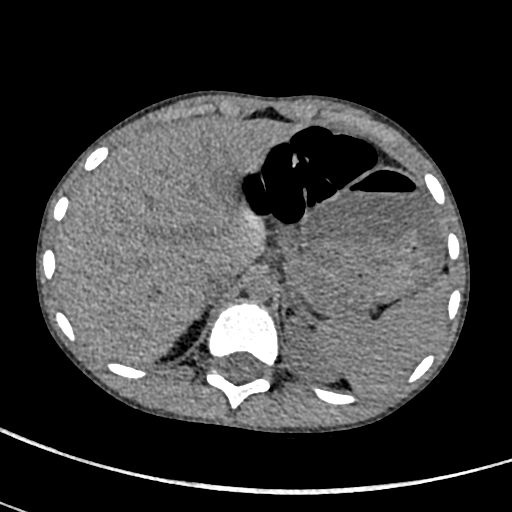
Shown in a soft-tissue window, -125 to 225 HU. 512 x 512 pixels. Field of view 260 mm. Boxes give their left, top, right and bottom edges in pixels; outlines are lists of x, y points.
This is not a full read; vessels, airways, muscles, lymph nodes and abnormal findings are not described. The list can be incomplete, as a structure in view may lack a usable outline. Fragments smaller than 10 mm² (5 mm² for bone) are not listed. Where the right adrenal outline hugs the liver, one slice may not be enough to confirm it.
Axial CT image, 8-year-old boy.
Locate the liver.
Outline (202, 116) (271, 119) (298, 125) (264, 144) (237, 180) (239, 200) (261, 230) (261, 250) (248, 267) (206, 296) (159, 358) (141, 365) (113, 361) (80, 339) (62, 304) (56, 250) (64, 218) (86, 179) (126, 142) (162, 124).
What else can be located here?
- Right adrenal gland: outline (212, 297) (215, 299) (214, 303) (207, 308) (203, 312) (200, 319) (196, 321) (203, 305) (209, 298)
- Spinal canal: left=221, top=351, right=259, bottom=383
- Large intestine: outline (310, 124) (329, 126) (368, 140) (381, 152) (382, 162) (311, 206) (294, 226) (280, 228) (270, 225) (260, 220) (246, 205) (240, 193) (240, 180) (253, 159) (271, 142)
- Pancreas: outline (288, 233) (295, 233) (297, 235) (298, 251) (303, 265) (308, 275) (320, 288) (334, 298) (356, 309) (375, 310) (374, 315) (367, 320) (348, 320) (328, 317) (312, 310) (298, 295) (284, 262) (280, 240)
- Left adrenal gland: left=281, top=286, right=299, bottom=322
- Left kidney: outline (293, 314) (300, 317) (308, 325) (319, 350) (339, 376) (340, 378) (338, 381) (329, 384) (318, 383) (307, 377) (295, 365) (288, 351) (284, 336) (284, 326) (288, 318)
- Stomach: outline (381, 166) (404, 170) (422, 183) (441, 221) (445, 259) (440, 272) (418, 287) (379, 305) (361, 308) (345, 302) (314, 278) (302, 256) (300, 229) (311, 210) (365, 173)
- Spleen: outline (444, 274) (450, 279) (450, 297) (444, 328) (435, 346) (397, 385) (375, 395) (359, 393) (321, 349) (316, 337) (318, 327) (328, 322) (371, 322)
- Skeleton: left=43, top=250, right=54, bottom=278; left=54, top=197, right=68, bottom=220; left=56, top=313, right=74, bottom=339; left=85, top=148, right=107, bottom=169; left=109, top=364, right=144, bottom=378; outline (213, 373) (221, 376) (226, 381) (235, 386) (242, 386) (253, 382) (257, 379) (263, 379) (269, 384) (269, 387) (265, 391) (248, 394) (235, 407) (232, 407) (230, 400) (225, 392) (220, 388) (209, 383) (207, 380) (207, 376); outline (242, 304) (257, 306) (265, 311) (271, 319) (277, 345) (277, 352) (271, 364) (262, 361) (246, 350) (236, 350) (221, 356) (213, 354) (210, 350) (212, 330) (221, 313) (228, 308); left=315, top=389, right=353, bottom=404; left=410, top=356, right=433, bottom=381; left=425, top=174, right=444, bottom=203; left=448, top=234, right=459, bottom=258; left=448, top=290, right=460, bottom=318
- Outer skin contour: outline (203, 90) (264, 96) (320, 95) (355, 102) (387, 116) (405, 129) (429, 154) (444, 176) (459, 210) (467, 242) (469, 296) (465, 318) (455, 346) (436, 376) (414, 397) (385, 417) (353, 429) (318, 435) (263, 433) (159, 417) (134, 409) (100, 388) (67, 357) (51, 335) (38, 299) (36, 247) (42, 216) (54, 188) (78, 156) (123, 119) (166, 98)